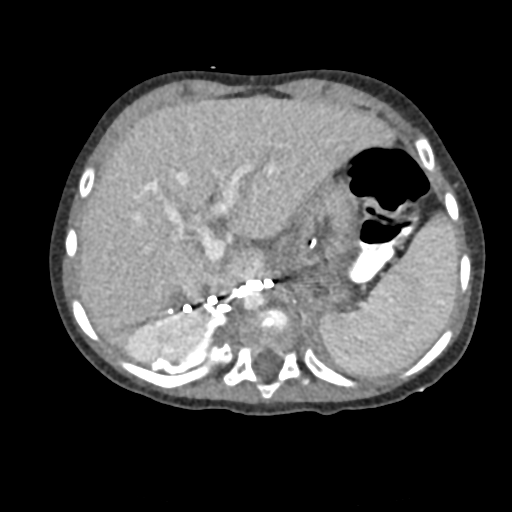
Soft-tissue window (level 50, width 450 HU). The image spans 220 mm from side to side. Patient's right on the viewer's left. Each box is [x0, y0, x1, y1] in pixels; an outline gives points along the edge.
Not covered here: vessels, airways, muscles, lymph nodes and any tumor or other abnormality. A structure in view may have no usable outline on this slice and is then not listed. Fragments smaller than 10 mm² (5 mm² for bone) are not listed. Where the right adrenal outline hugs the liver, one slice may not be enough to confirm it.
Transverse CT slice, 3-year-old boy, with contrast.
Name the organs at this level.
Spinal canal, liver, spleen, stomach, large intestine and right kidney.
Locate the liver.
Outline 232,98 295,98 350,106 386,122 393,129 394,143 391,146 368,145 344,158 315,186 291,224 282,232 268,237 250,238 236,233 228,223 238,205 239,191 233,184 220,189 190,215 203,255 216,264 238,248 253,247 265,256 262,267 243,281 207,294 194,280 185,282 177,300 132,329 119,349 102,334 88,313 79,275 80,225 100,171 122,134 147,112 181,102.
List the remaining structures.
- Spinal canal: outline 265,348 273,349 279,355 283,363 279,373 271,379 264,379 258,376 252,368 253,359
- Spleen: outline 437,212 443,212 451,223 457,254 453,304 442,331 433,344 402,371 371,378 343,372 320,336 320,317 356,311 375,285 406,254 415,236
- Stomach: outline 325,178 350,198 354,209 354,232 343,274 347,297 333,309 317,310 299,305 287,297 278,281 273,257 276,242 292,226 312,192
- Large intestine: outline 371,146 407,149 425,170 432,189 421,200 419,223 408,239 369,281 356,284 347,276 355,240 356,206 350,194 328,175 347,158
- Right kidney: outline 187,312 204,312 210,314 211,319 203,330 199,344 181,359 163,358 143,362 133,359 125,353 124,345 127,338 140,326 159,318
- Bones: [66, 230, 76, 255]; [73, 301, 97, 339]; [80, 169, 93, 196]; outline 225,344 227,344 230,348 229,351 231,358 228,361 213,362 209,365 208,370 205,374 178,386 163,387 157,385 130,372 122,365 123,363 133,364 165,376 181,375 201,364 213,347 221,348; outline 242,348 249,348 250,350 250,366 256,379 254,381 242,379 233,385 228,385 224,381 224,377 236,365 238,361 239,352; [258, 382, 279, 397]; [261, 310, 286, 328]; [278, 353, 299, 381]; outline 308,349 311,350 313,355 326,367 349,380 353,384 348,386 339,385 318,377 306,363 305,354; outline 447,331 449,331 451,335 444,348 422,368 413,373 405,375; [416, 139, 433, 169]; [445, 193, 458, 219]; [460, 256, 469, 289]
- Skin surface: outline 312,69 362,74 399,91 429,121 461,174 481,223 485,254 479,310 462,355 439,379 412,395 386,405 334,413 252,415 217,409 188,409 156,401 115,383 95,368 71,339 58,312 49,273 50,239 60,197 72,165 90,133 120,96 137,84 161,74 186,70 269,74